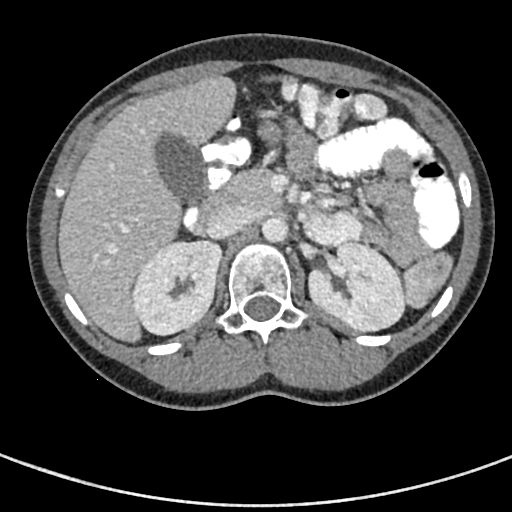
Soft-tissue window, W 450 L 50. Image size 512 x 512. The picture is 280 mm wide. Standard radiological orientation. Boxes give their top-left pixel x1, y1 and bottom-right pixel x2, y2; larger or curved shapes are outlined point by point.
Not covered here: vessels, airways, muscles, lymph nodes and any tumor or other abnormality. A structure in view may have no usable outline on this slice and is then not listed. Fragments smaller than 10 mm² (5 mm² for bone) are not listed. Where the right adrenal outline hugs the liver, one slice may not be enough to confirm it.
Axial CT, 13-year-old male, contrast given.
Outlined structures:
Liver: outline [217, 76, 227, 76, 235, 84, 235, 102, 226, 122, 202, 144, 174, 129, 162, 129, 151, 142, 150, 160, 154, 175, 181, 207, 179, 226, 173, 239, 149, 255, 131, 284, 130, 305, 140, 328, 139, 339, 129, 342, 115, 338, 103, 331, 86, 313, 62, 270, 59, 225, 72, 182, 80, 162, 98, 135, 127, 107]; x1=259 y1=74 x2=292 y2=82. Right kidney at outline [199, 240, 217, 243, 222, 252, 209, 309, 179, 331, 163, 335, 154, 333, 144, 326, 134, 310, 132, 293, 136, 280, 148, 260, 164, 245, 175, 241, 188, 243]. Gallbladder: outline [164, 131, 172, 131, 184, 136, 201, 153, 205, 166, 205, 186, 201, 197, 193, 203, 184, 203, 177, 200, 158, 178, 153, 162, 152, 147, 157, 137]. Large intestine: x1=182 y1=204 x2=198 y2=234; outline [234, 113, 239, 116, 241, 127, 251, 143, 251, 154, 229, 178, 211, 193, 207, 194, 208, 172, 201, 148, 220, 133]; outline [293, 77, 317, 82, 325, 88, 348, 88, 356, 95, 371, 93, 385, 103, 387, 114, 380, 119, 360, 123, 320, 138, 302, 120, 298, 106, 282, 98, 281, 81]; x1=403 y1=251 x2=453 y2=308. The duodenum is at outline [224, 188, 226, 188, 233, 197, 240, 200, 242, 203, 225, 205, 215, 209, 207, 219, 204, 235, 195, 235, 194, 231, 201, 202, 205, 198]. The pancreas is at x1=229 y1=169 x2=283 y2=207. Spinal canal: x1=246 y1=296 x2=277 y2=321. The small intestine is at outline [264, 108, 290, 113, 320, 141, 394, 116, 404, 119, 434, 147, 453, 182, 460, 212, 456, 232, 445, 244, 404, 268, 366, 242, 348, 240, 330, 247, 313, 242, 305, 235, 298, 219, 300, 210, 310, 202, 322, 211, 344, 209, 379, 224, 383, 219, 370, 207, 364, 187, 355, 179, 310, 181, 292, 176, 282, 151, 277, 146, 263, 143, 257, 135, 256, 113]. Left kidney at outline [348, 243, 362, 244, 380, 253, 400, 281, 404, 310, 389, 327, 358, 331, 315, 305, 310, 298, 310, 273, 315, 269, 327, 268, 337, 254, 336, 249]. Bones: x1=65 y1=293 x2=87 y2=323; x1=148 y1=342 x2=180 y2=355; outline [256, 244, 274, 248, 283, 257, 289, 272, 291, 303, 306, 315, 296, 327, 278, 326, 271, 330, 266, 342, 256, 330, 245, 329, 230, 333, 217, 321, 230, 307, 229, 283, 233, 262, 243, 249] with a hole [258, 294, 273, 297, 281, 304, 279, 311, 271, 319, 262, 322, 253, 320, 243, 311, 244, 304]; x1=356 y1=336 x2=390 y2=346; x1=431 y1=287 x2=452 y2=316; x1=459 y1=173 x2=471 y2=206. Skin surface: outline [250, 32, 338, 42, 398, 66, 428, 86, 451, 109, 473, 141, 487, 172, 493, 195, 495, 237, 491, 263, 477, 300, 449, 340, 418, 371, 396, 387, 370, 399, 346, 405, 313, 405, 267, 395, 199, 411, 150, 403, 113, 385, 82, 360, 50, 320, 32, 280, 26, 247, 30, 196, 46, 157, 76, 113, 107, 84, 163, 52, 207, 38].